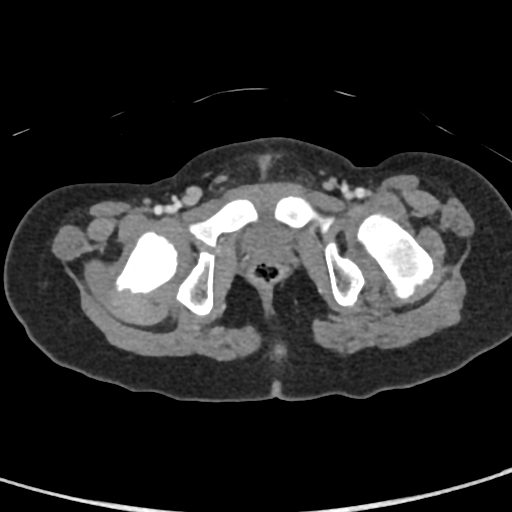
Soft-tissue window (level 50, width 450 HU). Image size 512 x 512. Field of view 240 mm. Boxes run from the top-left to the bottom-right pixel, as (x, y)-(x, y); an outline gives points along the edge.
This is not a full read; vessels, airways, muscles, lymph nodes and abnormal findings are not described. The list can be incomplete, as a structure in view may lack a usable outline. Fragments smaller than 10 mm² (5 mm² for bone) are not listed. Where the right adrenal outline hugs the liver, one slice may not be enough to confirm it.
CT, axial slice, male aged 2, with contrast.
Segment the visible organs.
| Label | Position |
|---|---|
| Right proximal femur | outline (149, 233) (159, 234) (171, 244) (177, 257) (175, 271) (165, 283) (146, 293) (121, 292) (117, 285) (118, 277) (139, 238); 5.7 cm² |
| Rectum | (247, 261)-(285, 284); 1.6 cm² |
| Urinary bladder | (251, 225)-(292, 247); 1.7 cm² |
| Left proximal femur | outline (371, 216) (385, 216) (394, 221) (408, 232) (431, 258) (433, 265) (431, 273) (415, 288) (410, 297) (403, 299) (395, 295) (393, 286) (375, 261) (366, 253) (358, 237) (360, 226); 8.0 cm² |
| Other bones | (177, 252)-(213, 315); outline (235, 200) (246, 200) (250, 202) (255, 210) (256, 218) (247, 222) (236, 230) (220, 233) (212, 245) (198, 238) (191, 231) (192, 226) (209, 219) (227, 204); (276, 197)-(315, 227); (322, 220)-(329, 229); (326, 244)-(363, 305) |
| Skin surface | outline (256, 138) (301, 140) (363, 165) (404, 152) (429, 152) (453, 158) (476, 170) (510, 200) (510, 341) (430, 381) (366, 397) (328, 396) (301, 401) (186, 401) (127, 389) (69, 369) (53, 361) (28, 336) (1, 294) (0, 263) (16, 227) (35, 202) (53, 190) (72, 184) (159, 180) (203, 152) |